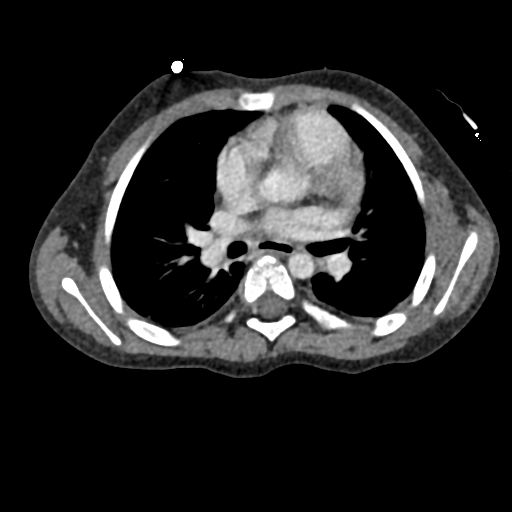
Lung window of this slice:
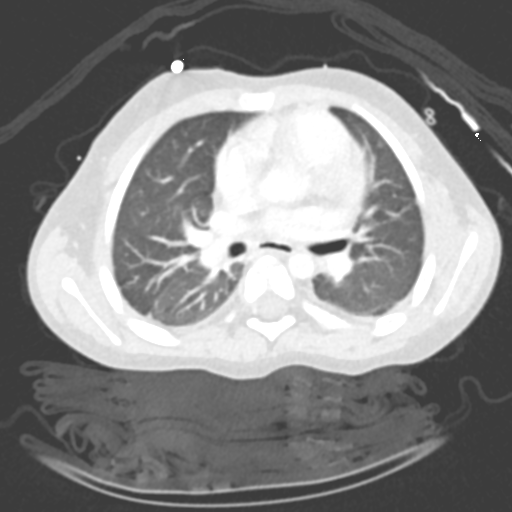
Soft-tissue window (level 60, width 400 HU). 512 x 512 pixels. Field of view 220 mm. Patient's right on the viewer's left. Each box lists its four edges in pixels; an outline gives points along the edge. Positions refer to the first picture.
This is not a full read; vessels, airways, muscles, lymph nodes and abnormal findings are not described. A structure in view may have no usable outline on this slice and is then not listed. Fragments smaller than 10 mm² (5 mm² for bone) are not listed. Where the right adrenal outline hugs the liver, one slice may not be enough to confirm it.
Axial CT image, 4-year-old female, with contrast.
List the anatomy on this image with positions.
Right lung at outline (224, 110) (250, 112) (254, 116) (227, 138) (216, 156) (213, 209) (205, 227) (199, 229) (186, 222) (184, 232) (187, 242) (198, 249) (196, 257) (209, 270) (211, 278) (221, 270) (227, 271) (234, 262) (241, 263) (243, 271) (227, 299) (207, 317) (188, 325) (164, 325) (132, 308) (114, 278) (111, 248) (120, 204) (140, 161) (171, 125) (196, 114); left=228, top=242, right=245, bottom=257. Heart at outline (296, 110) (316, 110) (327, 114) (361, 150) (364, 179) (359, 207) (350, 229) (340, 237) (305, 243) (273, 237) (212, 233) (209, 222) (218, 206) (217, 160) (224, 145) (259, 119). Esophagus: left=256, top=239, right=294, bottom=255. The vertebral canal is at left=258, top=291, right=284, bottom=319. Left lung at outline (335, 107) (362, 118) (391, 149) (411, 185) (421, 215) (423, 251) (419, 272) (407, 294) (378, 315) (348, 311) (319, 297) (312, 281) (323, 275) (337, 287) (357, 264) (379, 259) (376, 255) (353, 258) (350, 254) (354, 243) (372, 239) (366, 234) (372, 226) (365, 221) (377, 207) (366, 207) (365, 201) (381, 182) (374, 178) (375, 158) (371, 153) (368, 155) (368, 143) (360, 144) (356, 140) (333, 113). Bone at outline (65, 277) (70, 278) (74, 282) (81, 296) (93, 313) (119, 339) (119, 344) (115, 344) (91, 316) (84, 305) (74, 295) (63, 288) (62, 280); left=99, top=268, right=121, bottom=312; outline (143, 147) (144, 149) (133, 169) (121, 196) (113, 224) (107, 239) (105, 233) (105, 223) (108, 206) (113, 191) (126, 166) (136, 153); outline (131, 319) (139, 320) (161, 328) (178, 342) (174, 345) (162, 345) (144, 339) (130, 327) (128, 322); left=239, top=93, right=273, bottom=109; left=244, top=255, right=293, bottom=302; outline (286, 316) (292, 317) (294, 320) (293, 323) (282, 330) (271, 340) (262, 332) (250, 327) (247, 324) (247, 322) (252, 318) (255, 318) (262, 323) (272, 323) (278, 322); left=304, top=304, right=346, bottom=327; outline (354, 106) (363, 109) (373, 116) (397, 140) (417, 173) (423, 192) (422, 199) (419, 197) (408, 172) (394, 149) (382, 134) (361, 113) (358, 112) (354, 108); left=374, top=313, right=405, bottom=335; outline (430, 256) (433, 256) (434, 258) (434, 272) (424, 296) (417, 304) (414, 305) (414, 289) (422, 269); outline (473, 232) (477, 237) (475, 247) (459, 271) (443, 309) (436, 314) (434, 310) (447, 291) (454, 277) (466, 240). Body surface (skin) at outline (320, 68) (358, 74) (398, 96) (453, 159) (493, 221) (499, 242) (493, 282) (477, 312) (454, 337) (419, 359) (355, 373) (291, 365) (253, 377) (232, 377) (202, 369) (130, 369) (110, 365) (73, 347) (46, 322) (34, 301) (28, 277) (30, 256) (40, 227) (102, 131) (145, 86) (165, 74) (194, 70) (275, 77).